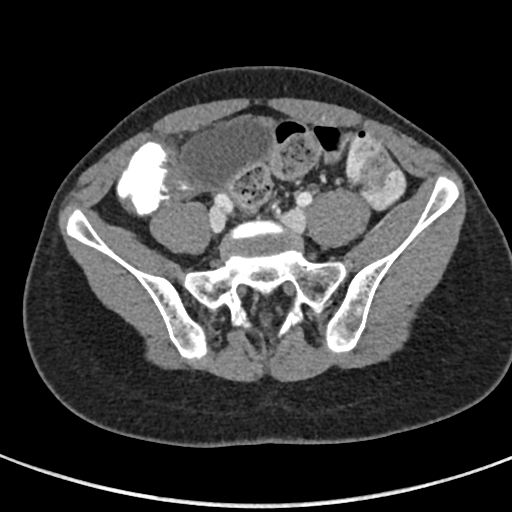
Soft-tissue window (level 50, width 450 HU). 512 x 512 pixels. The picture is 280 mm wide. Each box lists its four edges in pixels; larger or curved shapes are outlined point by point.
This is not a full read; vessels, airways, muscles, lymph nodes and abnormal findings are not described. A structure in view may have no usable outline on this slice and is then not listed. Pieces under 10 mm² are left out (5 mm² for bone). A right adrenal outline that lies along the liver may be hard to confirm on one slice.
Axial CT image, 13 y, male, contrast given.
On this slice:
The small intestine is at outline (177, 161) (187, 174) (198, 180) (217, 187) (218, 190) (215, 192) (202, 191) (187, 199) (174, 201) (174, 169). The large intestine is at outline (154, 138) (167, 139) (174, 148) (172, 196) (168, 203) (148, 216) (135, 218) (125, 212) (118, 203) (114, 185) (133, 152); outline (281, 117) (371, 133) (383, 143) (404, 171) (407, 178) (405, 193) (390, 207) (375, 210) (346, 179) (345, 155) (331, 165) (324, 165) (320, 156) (312, 168) (297, 179) (284, 181) (273, 175) (273, 192) (268, 201) (254, 216) (243, 215) (226, 187) (243, 171) (265, 164) (273, 157) (276, 148) (273, 121). Urinary bladder: outline (248, 115) (263, 118) (271, 128) (274, 139) (273, 151) (266, 161) (245, 167) (223, 185) (200, 179) (183, 167) (180, 152) (192, 137) (216, 125). Bones at outline (76, 210) (82, 213) (97, 236) (118, 257) (136, 270) (163, 278) (171, 284) (185, 312) (203, 333) (206, 351) (202, 356) (188, 358) (180, 353) (170, 338) (163, 316) (153, 298) (135, 275) (112, 257) (68, 234) (68, 220); outline (290, 250) (299, 252) (313, 264) (340, 263) (345, 275) (318, 312) (309, 304) (301, 302) (298, 305) (301, 317) (283, 333) (280, 330) (294, 310) (298, 297) (296, 286) (291, 280) (284, 280) (269, 291) (246, 283) (236, 286) (239, 307) (245, 314) (243, 322) (247, 325) (236, 324) (232, 320) (231, 310) (226, 303) (215, 308) (209, 307) (184, 283) (189, 273) (216, 270) (223, 267) (232, 256) (265, 257); left=232, top=221, right=282, bottom=238; outline (440, 177) (445, 177) (455, 184) (458, 190) (457, 197) (445, 211) (413, 238) (382, 276) (373, 293) (364, 327) (355, 345) (346, 351) (332, 350) (327, 343) (328, 324) (344, 301) (352, 280) (366, 266) (391, 254) (409, 236) (418, 223). Skin surface at outline (234, 66) (293, 66) (344, 80) (422, 128) (471, 175) (510, 239) (511, 248) (510, 373) (476, 405) (437, 423) (368, 441) (327, 445) (265, 443) (198, 449) (151, 443) (107, 431) (73, 413) (48, 389) (32, 362) (26, 344) (22, 298) (30, 261) (58, 187) (76, 163) (135, 108) (177, 82).